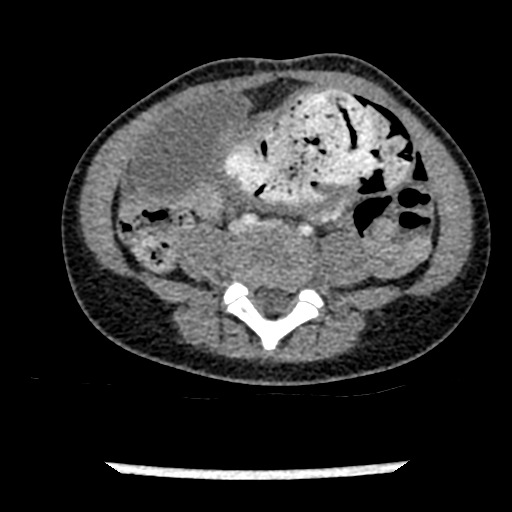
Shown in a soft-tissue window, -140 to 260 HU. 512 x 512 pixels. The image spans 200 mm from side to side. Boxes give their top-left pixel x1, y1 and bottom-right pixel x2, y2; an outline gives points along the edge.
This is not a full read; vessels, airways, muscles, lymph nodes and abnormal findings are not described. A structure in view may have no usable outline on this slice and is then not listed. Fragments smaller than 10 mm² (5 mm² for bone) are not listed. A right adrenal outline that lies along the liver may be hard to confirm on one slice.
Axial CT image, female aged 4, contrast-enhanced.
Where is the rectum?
Outline [276, 112, 288, 117, 286, 141, 291, 162, 313, 179, 344, 188, 345, 198, 333, 210, 314, 216, 266, 211, 243, 202, 222, 182, 218, 158, 225, 142, 250, 122]; about 11.7 cm² on this slice.
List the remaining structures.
- Large intestine: outline [124, 178, 143, 199, 184, 208, 195, 220, 195, 225, 181, 235, 175, 263, 169, 272, 158, 274, 147, 270, 118, 237, 117, 217, 121, 183]; outline [307, 86, 331, 86, 362, 94, 385, 104, 403, 120, 413, 136, 415, 155, 411, 169, 399, 185, 380, 193, 353, 194, 340, 183, 309, 175, 295, 163, 288, 141, 291, 120, 281, 108, 291, 93]; about 23.3 cm² on this slice
- Urinary bladder: outline [229, 92, 243, 95, 249, 102, 249, 108, 224, 137, 202, 182, 187, 194, 171, 200, 153, 200, 141, 195, 130, 176, 130, 155, 138, 136, 156, 118, 176, 106, 204, 96]; about 12.3 cm² on this slice
- Small intestine: outline [212, 172, 216, 175, 225, 189, 241, 204, 242, 209, 240, 211, 217, 219, 207, 219, 200, 217, 189, 208, 177, 202, 199, 188]; outline [418, 151, 425, 162, 433, 191, 431, 247, 425, 260, 412, 271, 378, 279, 372, 273, 361, 241, 340, 229, 336, 223, 359, 198, 399, 187, 410, 175]; about 13.1 cm² on this slice
- Skeleton: outline [235, 282, 240, 283, 247, 289, 246, 297, 265, 320, 277, 321, 286, 317, 300, 300, 300, 293, 306, 289, 313, 290, 320, 298, 322, 305, 316, 309, 318, 313, 315, 317, 302, 322, 282, 336, 273, 349, 266, 349, 260, 336, 242, 319, 227, 310, 228, 305, 224, 301, 224, 295, 227, 289]
- Outer skin contour: outline [325, 53, 352, 56, 382, 71, 439, 122, 469, 161, 487, 207, 490, 250, 481, 287, 461, 321, 437, 345, 407, 363, 362, 377, 296, 387, 253, 386, 204, 377, 132, 353, 106, 337, 89, 320, 74, 295, 62, 248, 64, 198, 74, 168, 89, 144, 135, 102, 202, 64, 227, 58, 287, 58]